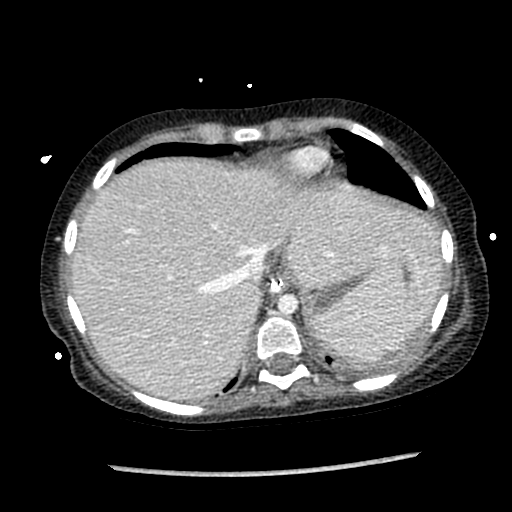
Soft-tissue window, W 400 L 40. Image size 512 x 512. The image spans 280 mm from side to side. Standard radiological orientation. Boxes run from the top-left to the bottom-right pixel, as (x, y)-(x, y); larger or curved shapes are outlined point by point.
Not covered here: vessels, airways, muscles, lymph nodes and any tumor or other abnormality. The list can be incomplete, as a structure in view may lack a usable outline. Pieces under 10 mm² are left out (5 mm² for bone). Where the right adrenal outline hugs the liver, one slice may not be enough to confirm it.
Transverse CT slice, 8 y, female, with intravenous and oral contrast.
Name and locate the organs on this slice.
Liver: outline (161, 160) (267, 169) (303, 190) (352, 193) (424, 218) (437, 234) (443, 260) (441, 286) (432, 312) (402, 345) (400, 335) (406, 314) (409, 276) (401, 260) (391, 259) (306, 293) (288, 252) (277, 244) (266, 252) (263, 259) (259, 300) (249, 342) (237, 371) (227, 382) (217, 392) (196, 399) (174, 399) (140, 389) (112, 369) (96, 349) (76, 299) (73, 265) (82, 222) (96, 195) (128, 170); about 157.9 cm² on this slice. The right lung is at outline (172, 143) (201, 144) (204, 146) (226, 144) (231, 147) (231, 150) (226, 153) (218, 153) (215, 155) (157, 155) (155, 157) (143, 157) (134, 163) (125, 165) (125, 163) (133, 156) (140, 152) (144, 152) (152, 146); about 3.2 cm² on this slice. Esophagus: (267, 271)-(290, 294); about 1.3 cm² on this slice. Spinal canal: (268, 352)-(293, 373). Heart: (274, 143)-(334, 178); about 4.7 cm² on this slice. The spleen is at outline (391, 262) (402, 266) (406, 284) (406, 302) (397, 342) (393, 350) (378, 361) (366, 364) (348, 362) (319, 337) (314, 328) (314, 316); about 18.7 cm² on this slice. Left lung at outline (335, 129) (345, 130) (364, 138) (386, 152) (408, 176) (424, 205) (420, 207) (388, 193) (351, 181) (348, 177) (346, 153) (330, 133); about 9.2 cm² on this slice. Skeleton at (64, 221)-(77, 252); (67, 297)-(84, 331); (93, 160)-(115, 188); outline (137, 393) (141, 393) (150, 397) (178, 404) (194, 406) (200, 408) (200, 411) (194, 414) (176, 414) (168, 412) (145, 403) (136, 395); (234, 128)-(259, 141); (257, 317)-(301, 359); outline (299, 365) (304, 366) (308, 374) (299, 377) (286, 388) (283, 389) (275, 384) (261, 380) (259, 378) (259, 374) (262, 370) (265, 370) (269, 374) (274, 376) (285, 376) (290, 374); (352, 124)-(381, 144); (355, 374)-(394, 390); (415, 177)-(433, 205); (432, 295)-(447, 329); (441, 231)-(453, 261). Outer skin contour at outline (306, 98) (352, 100) (393, 115) (437, 151) (466, 190) (475, 212) (489, 290) (486, 324) (468, 362) (442, 383) (384, 403) (297, 417) (231, 423) (160, 421) (122, 411) (89, 393) (74, 378) (45, 319) (40, 297) (40, 265) (47, 228) (58, 198) (76, 166) (105, 135) (140, 116) (174, 109) (247, 108).